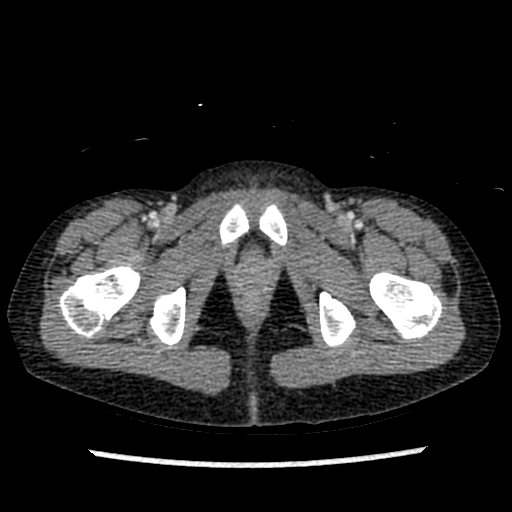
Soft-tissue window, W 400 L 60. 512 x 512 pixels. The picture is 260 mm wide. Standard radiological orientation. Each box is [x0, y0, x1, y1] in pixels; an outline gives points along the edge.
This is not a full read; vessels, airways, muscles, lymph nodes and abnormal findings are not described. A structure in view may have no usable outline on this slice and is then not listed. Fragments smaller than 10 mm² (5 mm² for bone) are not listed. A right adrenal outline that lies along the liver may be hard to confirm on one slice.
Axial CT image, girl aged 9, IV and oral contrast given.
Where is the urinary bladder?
At [239, 243, 263, 262].
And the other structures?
Right proximal femur: outline 121,266 130,266 140,271 140,282 136,291 127,302 107,318 96,334 91,337 81,335 69,324 62,312 62,295 82,276 98,275
Rectum: [238, 285, 267, 320]
Left proximal femur: outline 381,272 421,282 429,287 439,301 441,313 428,332 418,338 408,339 374,300 369,291 369,284 372,278
Other bones: [150, 287, 185, 345]; [220, 205, 248, 243]; [259, 205, 287, 245]; [319, 292, 355, 346]
Outer skin contour: outline 247,159 292,164 333,186 370,186 403,192 442,211 475,252 497,303 499,329 483,368 451,389 387,413 317,425 247,428 192,425 141,415 50,385 28,369 12,332 8,306 24,261 55,218 95,196 132,188 168,190 181,186 211,167